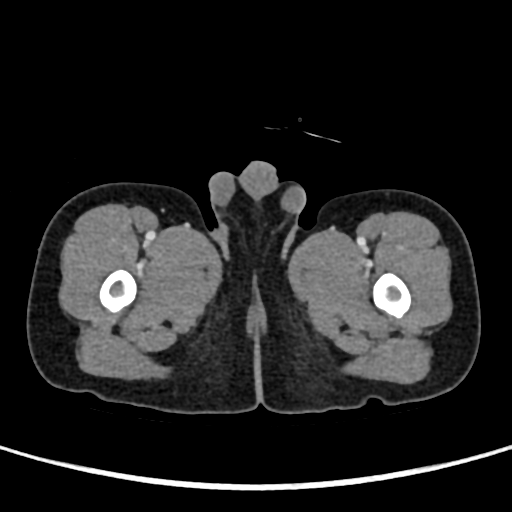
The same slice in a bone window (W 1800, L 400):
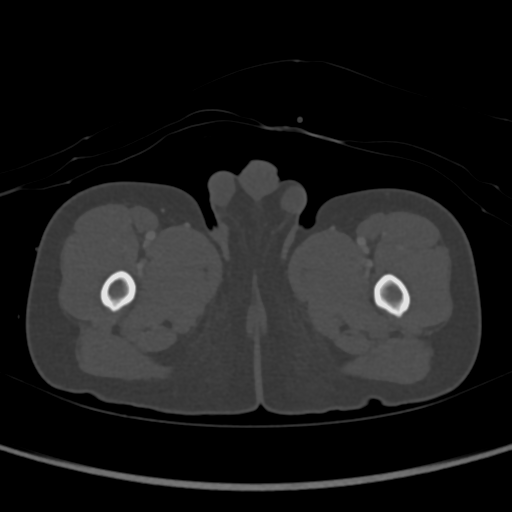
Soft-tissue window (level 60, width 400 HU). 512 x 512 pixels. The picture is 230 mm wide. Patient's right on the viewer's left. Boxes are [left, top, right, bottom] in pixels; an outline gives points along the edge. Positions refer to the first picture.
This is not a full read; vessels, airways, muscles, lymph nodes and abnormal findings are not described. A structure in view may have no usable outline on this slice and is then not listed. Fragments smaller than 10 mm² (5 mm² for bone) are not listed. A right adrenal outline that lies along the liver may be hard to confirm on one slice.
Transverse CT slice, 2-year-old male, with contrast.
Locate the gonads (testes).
At [209, 172, 234, 204]; [280, 187, 305, 212].
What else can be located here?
- Bones: [99, 270, 136, 312]; [373, 273, 410, 317]
- Skin surface: outline 255,163 266,164 290,181 299,182 306,190 305,198 312,207 350,193 393,189 425,196 454,218 471,251 480,310 479,344 474,361 463,379 441,395 414,403 376,403 306,415 252,411 206,416 171,414 111,403 67,391 45,379 30,353 26,314 37,251 56,212 78,193 116,182 159,184 201,198 209,187 208,178 214,172 230,172